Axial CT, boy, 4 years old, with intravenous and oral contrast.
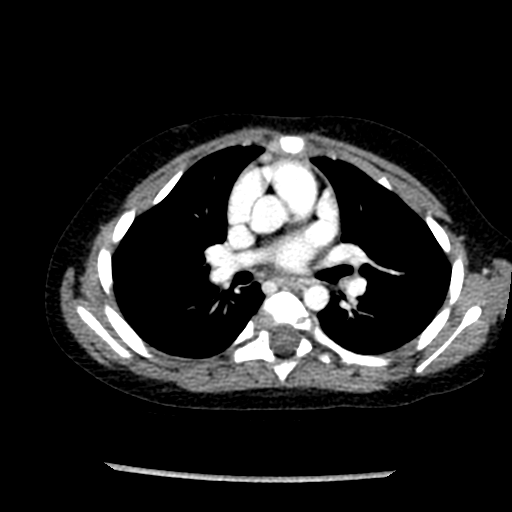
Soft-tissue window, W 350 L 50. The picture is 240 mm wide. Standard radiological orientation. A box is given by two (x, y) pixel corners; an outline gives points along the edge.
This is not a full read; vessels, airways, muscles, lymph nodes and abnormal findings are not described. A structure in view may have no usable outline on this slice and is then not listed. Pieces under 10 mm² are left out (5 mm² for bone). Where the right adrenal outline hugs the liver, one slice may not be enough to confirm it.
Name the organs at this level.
Right lung, heart, vertebral canal, esophagus and left lung.
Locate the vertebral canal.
At (272, 327)-(299, 354).
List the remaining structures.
Right lung: outline (237, 147) (254, 147) (259, 151) (242, 167) (229, 188) (225, 200) (224, 238) (205, 246) (201, 251) (202, 263) (194, 266) (207, 269) (205, 280) (213, 292) (205, 299) (197, 299) (183, 311) (196, 312) (204, 303) (207, 323) (222, 302) (220, 313) (224, 317) (228, 308) (236, 304) (237, 297) (255, 284) (263, 297) (241, 330) (222, 349) (203, 356) (170, 353) (146, 340) (125, 315) (116, 294) (112, 262) (131, 226) (160, 204) (191, 168) (217, 152) with a hole (206, 205) (210, 212) (206, 220) (198, 220) (191, 214) (192, 211) (202, 214); area 37.3 cm²
Heart: outline (270, 158) (303, 160) (315, 165) (324, 174) (335, 196) (339, 240) (331, 259) (317, 270) (303, 274) (274, 273) (243, 260) (230, 245) (228, 201) (232, 189) (251, 164); area 24.0 cm²
Esophagus: (277, 276)-(307, 291)
Left lung: outline (320, 157) (356, 167) (398, 197) (427, 226) (449, 264) (447, 290) (430, 321) (414, 337) (392, 349) (376, 353) (354, 351) (334, 340) (322, 327) (318, 315) (328, 305) (335, 304) (350, 314) (357, 307) (368, 284) (361, 268) (374, 262) (357, 241) (342, 240) (336, 193) (314, 162); area 32.4 cm²
Bone: outline (78, 307) (82, 307) (89, 312) (107, 333) (129, 355) (126, 357) (120, 355) (90, 327) (79, 314) (77, 310); (97, 249)-(111, 291); outline (107, 306) (111, 308) (136, 334) (149, 355) (148, 356) (137, 352) (122, 339) (108, 319) (105, 312); (112, 211)-(134, 241); outline (179, 172) (181, 172) (181, 174) (167, 194) (159, 201) (154, 203) (154, 199) (163, 187); (235, 322)-(253, 343); outline (262, 331) (267, 332) (268, 347) (273, 355) (273, 360) (268, 361) (262, 358) (257, 358) (236, 361) (236, 351) (256, 340) (259, 337) (260, 332); (264, 291)-(310, 329); (274, 362)-(295, 379); (280, 137)-(303, 153); (297, 339)-(311, 356); outline (316, 328) (324, 336) (340, 348) (359, 356) (380, 358) (384, 360) (385, 363) (379, 366) (372, 366) (354, 362) (348, 363) (344, 361) (343, 358) (335, 350) (321, 342) (316, 337); (322, 356)-(329, 362); (379, 178)-(389, 187); outline (473, 306) (477, 306) (481, 310) (477, 319) (474, 322) (465, 326) (441, 352) (420, 371) (417, 371) (417, 368) (452, 336) (462, 322) (465, 313); outline (445, 309) (448, 309) (449, 311) (445, 323) (430, 342) (419, 349) (418, 343) (423, 332) (433, 320); (427, 217)-(449, 251); (450, 259)-(463, 303)
Body surface (skin): outline (225, 113) (364, 118) (410, 136) (450, 169) (483, 214) (510, 235) (511, 240) (510, 303) (490, 356) (475, 379) (453, 391) (391, 408) (204, 411) (165, 407) (132, 397) (98, 380) (63, 352) (46, 319) (45, 284) (53, 250) (76, 211) (102, 178) (142, 142) (174, 126)